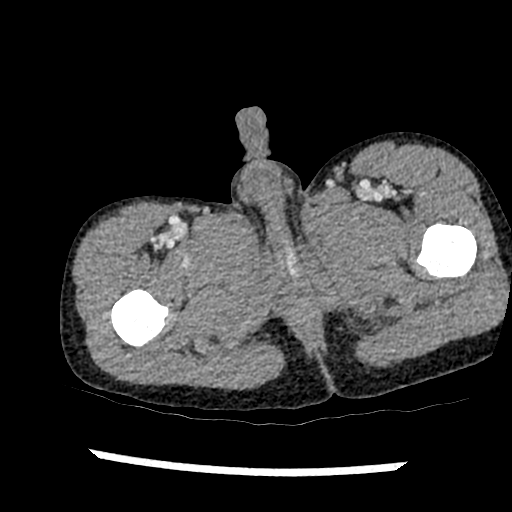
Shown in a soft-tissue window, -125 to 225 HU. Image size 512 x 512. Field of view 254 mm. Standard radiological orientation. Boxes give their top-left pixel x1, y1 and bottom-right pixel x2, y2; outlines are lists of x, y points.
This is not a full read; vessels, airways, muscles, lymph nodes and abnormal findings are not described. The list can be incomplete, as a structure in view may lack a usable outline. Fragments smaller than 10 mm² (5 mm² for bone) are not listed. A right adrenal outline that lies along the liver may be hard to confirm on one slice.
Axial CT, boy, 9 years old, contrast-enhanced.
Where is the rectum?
At x1=292 y1=306 x2=318 y2=335; about 1.6 cm² on this slice.
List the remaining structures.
- Skeleton: x1=111 y1=289 x2=168 y2=346; outline [438, 223, 460, 225, 469, 230, 474, 237, 476, 242, 475, 257, 471, 266, 463, 275, 438, 277, 432, 275, 424, 266, 417, 262, 423, 235, 430, 226]
- Outer skin contour: outline [251, 109, 258, 111, 265, 120, 273, 155, 303, 177, 314, 174, 342, 150, 392, 132, 414, 132, 442, 140, 478, 168, 510, 220, 511, 240, 510, 302, 495, 343, 483, 359, 463, 369, 376, 397, 337, 398, 297, 409, 255, 411, 202, 411, 155, 405, 96, 389, 74, 373, 62, 347, 59, 308, 66, 261, 82, 225, 104, 206, 131, 197, 153, 195, 203, 200, 224, 197, 243, 156, 238, 119]